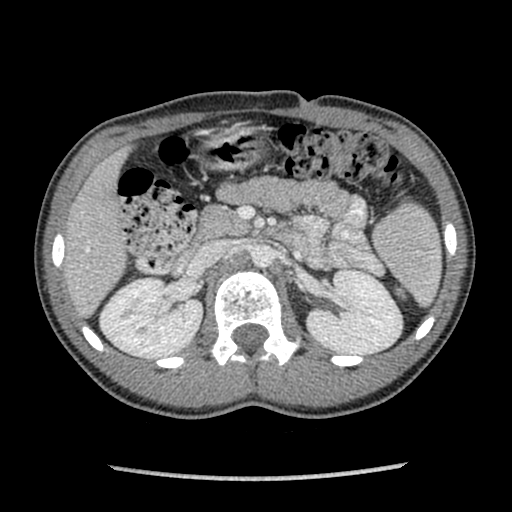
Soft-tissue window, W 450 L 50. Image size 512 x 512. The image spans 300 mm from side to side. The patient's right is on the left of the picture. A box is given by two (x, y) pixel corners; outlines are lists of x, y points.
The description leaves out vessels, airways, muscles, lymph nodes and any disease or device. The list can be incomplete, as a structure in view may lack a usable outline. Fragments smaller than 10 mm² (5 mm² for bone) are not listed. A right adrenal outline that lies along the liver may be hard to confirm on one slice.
Axial CT image, 12-year-old boy, IV and oral contrast given.
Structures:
| Organ or tissue | Where |
|---|---|
| Spinal canal | (231, 323)-(269, 350) |
| Liver | outline (134, 145) (137, 147) (127, 157) (116, 183) (127, 265) (113, 289) (91, 316) (84, 318) (74, 306) (64, 272) (70, 208) (93, 170) (105, 157); about 25.5 cm² on this slice |
| Spleen | outline (404, 200) (417, 202) (430, 214) (441, 241) (440, 282) (435, 299) (427, 309) (419, 307) (408, 291) (406, 300) (395, 296) (393, 291) (399, 283) (377, 253) (371, 239) (375, 223); about 18.4 cm² on this slice |
| Stomach | outline (248, 127) (262, 128) (268, 133) (273, 153) (267, 161) (248, 169) (230, 173) (213, 173) (202, 169) (198, 165) (195, 157) (197, 143) (223, 132); about 9.8 cm² on this slice |
| Pancreas | (199, 203)-(252, 238); about 4.5 cm² on this slice |
| Duodenum | outline (198, 224) (203, 232) (204, 239) (196, 247) (181, 275) (177, 278) (173, 278) (171, 275) (172, 266) (176, 259) (190, 244) (198, 228); about 2.0 cm² on this slice |
| Small intestine | outline (257, 175) (274, 175) (296, 182) (313, 178) (321, 182) (333, 180) (341, 189) (363, 197) (367, 205) (363, 234) (383, 264) (384, 275) (378, 277) (360, 268) (316, 270) (302, 265) (283, 243) (261, 234) (263, 229) (282, 222) (286, 218) (283, 214) (266, 214) (251, 204) (233, 205) (215, 199) (216, 188) (224, 180) (241, 182); about 32.5 cm² on this slice |
| Large intestine | outline (135, 165) (163, 177) (184, 194) (197, 210) (195, 231) (166, 275) (142, 273) (129, 253) (117, 187) (120, 176); (157, 135)-(192, 168); outline (291, 121) (353, 134) (365, 131) (384, 138) (389, 149) (400, 157) (407, 177) (406, 184) (397, 190) (383, 189) (371, 174) (353, 185) (334, 174) (324, 180) (314, 175) (302, 180) (284, 177) (277, 169) (282, 152) (274, 140) (274, 131) (281, 124); about 46.3 cm² on this slice |
| Right kidney | outline (148, 276) (164, 282) (162, 300) (155, 315) (157, 317) (187, 300) (196, 299) (202, 305) (201, 322) (190, 343) (175, 354) (155, 359) (124, 353) (110, 342) (99, 326) (100, 313) (111, 296) (126, 284); about 20.0 cm² on this slice |
| Left kidney | outline (342, 270) (358, 270) (373, 276) (386, 289) (399, 310) (403, 321) (401, 333) (385, 349) (361, 355) (340, 353) (319, 343) (309, 332) (306, 319) (310, 311) (322, 310) (339, 315) (346, 310) (332, 291) (333, 276); about 19.2 cm² on this slice |
| Skeleton | (52, 234)-(64, 266); (82, 326)-(103, 350); (156, 356)-(183, 368); outline (239, 272) (255, 272) (262, 275) (277, 294) (283, 334) (289, 342) (297, 343) (289, 358) (281, 365) (272, 353) (267, 359) (261, 358) (267, 353) (263, 345) (269, 337) (269, 332) (259, 323) (246, 322) (238, 325) (230, 335) (237, 346) (234, 354) (243, 356) (245, 361) (228, 358) (221, 365) (212, 352) (218, 338) (214, 309) (217, 291) (226, 279); (331, 355)-(362, 366); (415, 317)-(433, 339); (444, 224)-(456, 254) |
| Outer skin contour | outline (221, 90) (286, 90) (308, 98) (339, 95) (386, 108) (416, 125) (437, 146) (453, 170) (473, 225) (475, 264) (469, 293) (455, 327) (437, 354) (408, 385) (386, 401) (363, 411) (328, 419) (302, 419) (261, 407) (245, 407) (204, 419) (165, 417) (132, 407) (106, 392) (75, 361) (54, 333) (36, 285) (34, 241) (42, 201) (60, 162) (86, 133) (106, 120) (182, 96) |